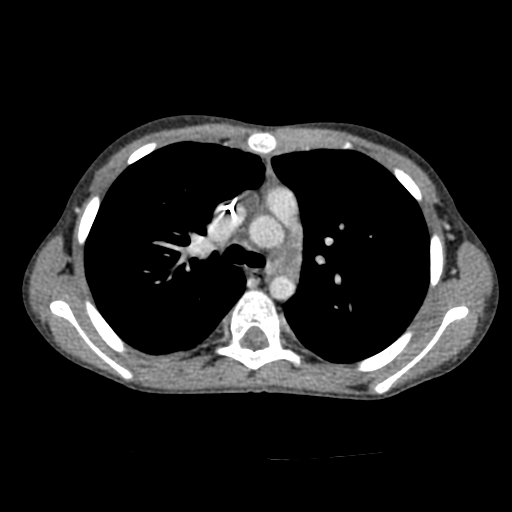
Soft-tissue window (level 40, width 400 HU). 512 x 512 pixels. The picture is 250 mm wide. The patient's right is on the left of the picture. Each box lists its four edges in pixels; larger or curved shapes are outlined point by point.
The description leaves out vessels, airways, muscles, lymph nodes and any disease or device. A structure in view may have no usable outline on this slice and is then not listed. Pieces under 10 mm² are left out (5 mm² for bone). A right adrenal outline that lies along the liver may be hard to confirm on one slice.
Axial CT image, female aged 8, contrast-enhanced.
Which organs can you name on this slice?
Vertebral canal, right lung, left lung and esophagus.
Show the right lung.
Outline (180, 142) (216, 144) (257, 156) (263, 165) (263, 179) (258, 187) (242, 189) (218, 202) (209, 220) (203, 224) (203, 233) (192, 229) (187, 231) (189, 241) (186, 245) (165, 239) (150, 242) (179, 255) (165, 269) (167, 276) (152, 282) (155, 285) (168, 282) (181, 266) (189, 273) (193, 258) (205, 261) (215, 253) (221, 260) (229, 247) (233, 265) (242, 272) (245, 285) (243, 292) (200, 341) (166, 353) (148, 353) (125, 341) (101, 313) (86, 277) (84, 254) (100, 206) (117, 178) (145, 156).
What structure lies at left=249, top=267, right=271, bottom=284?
Esophagus.
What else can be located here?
Vertebral canal: left=243, top=327, right=265, bottom=345
Left lung: outline (313, 150) (351, 150) (382, 166) (417, 203) (429, 238) (429, 280) (411, 320) (388, 345) (355, 361) (331, 361) (308, 348) (297, 337) (284, 312) (285, 304) (296, 294) (300, 284) (304, 227) (298, 198) (276, 174) (272, 159) with a hole (326, 235) (334, 239) (331, 246) (323, 243) with a hole (317, 253) (326, 259) (322, 266) (313, 260) with a hole (337, 271) (342, 276) (340, 286) (333, 282)
Bone: outline (57, 300) (60, 300) (68, 305) (77, 324) (87, 338) (103, 354) (119, 366) (127, 370) (131, 375) (130, 377) (124, 377) (112, 367) (90, 347) (76, 327) (69, 320) (55, 314) (51, 310) (50, 304); outline (94, 198) (98, 200) (97, 211) (86, 236) (80, 241) (78, 239) (80, 221) (86, 207); outline (88, 304) (93, 307) (101, 316) (119, 339) (121, 344) (120, 350) (115, 350) (108, 345) (99, 334) (87, 311); left=128, top=144, right=154, bottom=162; outline (253, 291) (262, 293) (272, 302) (278, 319) (279, 345) (283, 350) (288, 350) (296, 355) (299, 358) (298, 363) (288, 359) (275, 359) (255, 369) (249, 368) (241, 361) (219, 352) (222, 348) (235, 342) (231, 329) (233, 312) (241, 299) with a hole (251, 325) (257, 325) (263, 330) (269, 342) (268, 348) (254, 352) (250, 349) (241, 350) (239, 348) (236, 341); left=248, top=134, right=275, bottom=152; outline (406, 334) (409, 336) (406, 344) (402, 350) (389, 362) (377, 369) (369, 371) (365, 371) (361, 368) (366, 360) (383, 351); outline (460, 306) (464, 306) (467, 308) (468, 312) (465, 316) (451, 321) (444, 328) (435, 343) (422, 357) (398, 377) (386, 390) (381, 392) (377, 391) (375, 388) (378, 384) (405, 367) (427, 346) (439, 329) (446, 313) (450, 309); left=395, top=170, right=421, bottom=198; left=430, top=237, right=442, bottom=283
Body surface (skin): outline (189, 114) (267, 125) (350, 123) (387, 134) (419, 154) (443, 182) (486, 249) (495, 269) (498, 285) (495, 313) (474, 350) (448, 372) (380, 399) (283, 393) (150, 393) (108, 379) (58, 352) (35, 327) (24, 304) (23, 280) (32, 256) (58, 219) (82, 175) (104, 149) (147, 122)